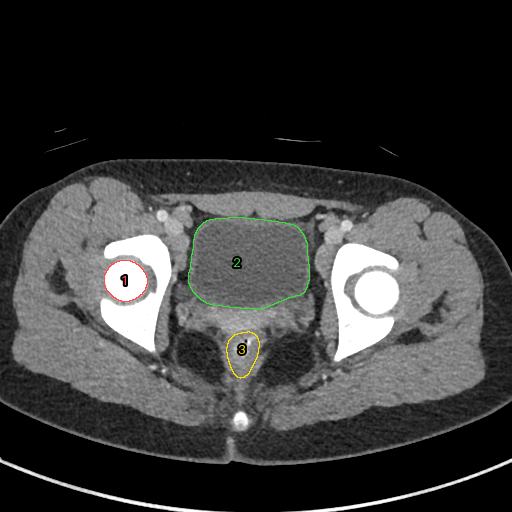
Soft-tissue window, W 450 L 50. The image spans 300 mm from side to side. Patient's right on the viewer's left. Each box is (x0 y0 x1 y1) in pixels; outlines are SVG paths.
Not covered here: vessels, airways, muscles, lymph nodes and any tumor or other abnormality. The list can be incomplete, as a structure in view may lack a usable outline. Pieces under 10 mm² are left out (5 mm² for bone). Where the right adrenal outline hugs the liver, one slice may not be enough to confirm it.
Transverse CT slice, 12 y, girl, with contrast.
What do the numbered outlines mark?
1: head of the right femur
2: bladder
3: rectum
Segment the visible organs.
[{"structure": "bladder", "location": ["outline M228 217L264 219L297 226L307 242L309 280L305 291L257 309L213 305L201 300L188 283L194 234L206 220Z"]},
{"structure": "rectum", "location": ["(226 331 259 378)"]},
{"structure": "gonads", "location": ["(172 282 210 334)", "(284 294 313 333)"]},
{"structure": "head of the right femur", "location": ["(104 260 147 301)"]},
{"structure": "head of the left femur", "location": ["(354 271 399 314)"]},
{"structure": "remaining bones", "location": ["outline M144 234L154 235L160 239L167 248L171 266V275L159 305L152 351L109 326L100 310V302L103 298L124 306L139 302L149 293L156 291V275L148 264L133 255H118L113 258L104 256V250L110 243Z", "(234 412 247 425)", "outline M348 243H358L373 248L390 255L397 261L398 266L394 270L379 265L365 267L350 275L343 287V292L353 307L362 314L377 318L390 316L394 321L391 329L375 343L335 360L339 328L332 293L331 272L338 250Z"]},
{"structure": "body surface (skin)", "location": ["outline M125 158H219L308 164L395 176L432 191L486 233L510 262V405L463 427L395 449L323 463L279 466L205 465L141 455L66 433L1 405V218L33 192L76 170L97 162Z"]}]